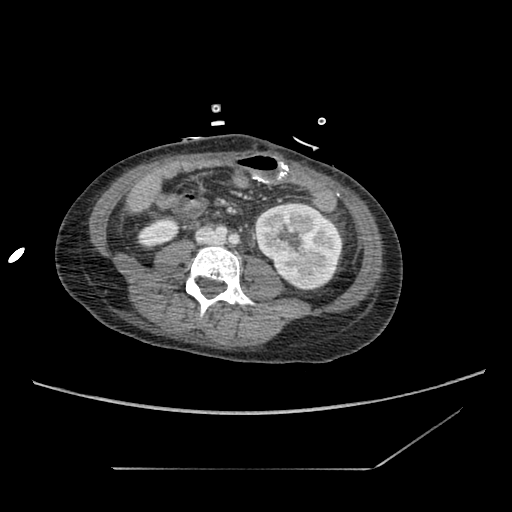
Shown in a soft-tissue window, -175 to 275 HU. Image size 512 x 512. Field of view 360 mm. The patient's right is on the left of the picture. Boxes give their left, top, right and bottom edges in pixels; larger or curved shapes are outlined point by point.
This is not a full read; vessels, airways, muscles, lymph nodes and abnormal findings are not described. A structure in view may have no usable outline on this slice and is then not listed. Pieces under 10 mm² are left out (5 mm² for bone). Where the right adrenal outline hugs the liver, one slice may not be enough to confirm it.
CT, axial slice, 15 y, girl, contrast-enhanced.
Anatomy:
The liver is at outline (160, 168) (162, 170) (162, 183) (156, 198) (145, 208) (134, 213) (129, 212) (127, 208) (127, 198) (131, 190) (144, 177); 4.8 cm². The small intestine is at outline (162, 192) (168, 192) (172, 194) (190, 193) (205, 198) (208, 200) (209, 203) (200, 215) (195, 217) (187, 217) (172, 209) (158, 207) (156, 204) (156, 200) (160, 193); outline (259, 152) (265, 152) (284, 164) (294, 166) (331, 186) (336, 196) (335, 207) (331, 211) (317, 208) (312, 203) (309, 191) (290, 181) (267, 183) (250, 178) (249, 186) (246, 188) (227, 184) (224, 182) (233, 173) (233, 170) (227, 166) (199, 167) (189, 171) (180, 171) (170, 177) (166, 177) (162, 167) (167, 162) (181, 159); 22.3 cm². Right kidney: outline (166, 217) (171, 218) (177, 224) (177, 233) (173, 237) (164, 242) (149, 247) (145, 247) (137, 241) (137, 235) (144, 227) (160, 218); 4.2 cm². Left kidney at outline (288, 203) (302, 204) (317, 210) (332, 222) (340, 237) (341, 245) (333, 275) (326, 283) (312, 289) (299, 288) (287, 282) (258, 245) (256, 222) (259, 216) (270, 208); 27.2 cm². Bones: outline (211, 246) (219, 246) (238, 259) (239, 286) (244, 295) (252, 303) (235, 301) (231, 304) (220, 299) (210, 304) (201, 314) (201, 305) (194, 296) (186, 291) (186, 282) (191, 276) (191, 265) (198, 253) (202, 249) with a hole (199, 274) (222, 279) (228, 285) (227, 289) (212, 299) (206, 299) (193, 280) (193, 278). Skin surface: outline (220, 132) (252, 136) (303, 151) (351, 177) (381, 206) (399, 243) (401, 288) (388, 323) (365, 346) (326, 363) (254, 363) (209, 357) (152, 345) (120, 333) (99, 321) (66, 290) (56, 268) (56, 241) (68, 210) (88, 185) (114, 164) (139, 152) (185, 138).